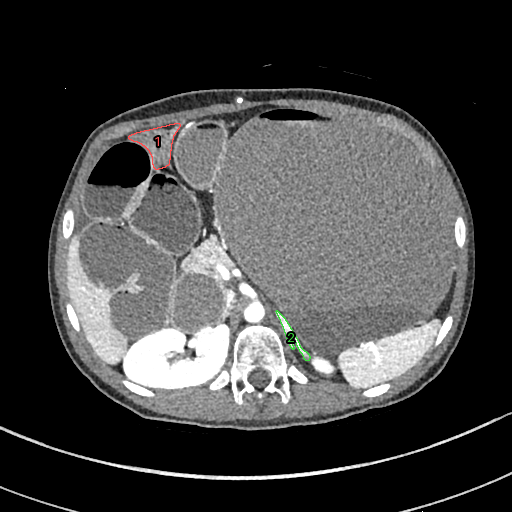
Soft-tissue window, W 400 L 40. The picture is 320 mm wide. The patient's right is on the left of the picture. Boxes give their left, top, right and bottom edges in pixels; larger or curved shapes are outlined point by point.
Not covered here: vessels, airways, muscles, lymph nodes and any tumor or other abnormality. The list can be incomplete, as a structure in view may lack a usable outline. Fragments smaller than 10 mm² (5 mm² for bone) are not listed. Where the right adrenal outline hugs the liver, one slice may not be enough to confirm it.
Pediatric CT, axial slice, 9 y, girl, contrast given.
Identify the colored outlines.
1: large intestine
2: left adrenal gland
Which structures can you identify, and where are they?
| Organ or tissue | Where |
|---|---|
| Liver | outline (75, 235) (78, 240) (77, 256) (83, 274) (92, 286) (107, 290) (106, 306) (109, 318) (113, 327) (126, 341) (123, 356) (117, 363) (108, 363) (96, 353) (84, 331) (68, 291) (67, 260) (70, 245) |
| Small intestine | outline (122, 141) (144, 148) (153, 170) (170, 174) (182, 183) (194, 196) (200, 215) (199, 235) (177, 261) (169, 305) (170, 324) (133, 340) (114, 324) (108, 307) (109, 290) (93, 284) (80, 261) (80, 204) (84, 181) (103, 152) |
| Right kidney | outline (220, 324) (226, 325) (229, 331) (226, 358) (219, 371) (205, 383) (179, 388) (154, 388) (140, 385) (126, 375) (122, 366) (124, 356) (139, 340) (166, 329) (176, 330) (185, 337) (185, 343) (169, 349) (164, 359) (169, 364) (186, 363) (196, 359) (196, 346) (201, 337) |
| Large intestine | outline (174, 123) (179, 123) (180, 126) (173, 136) (169, 164) (165, 167) (155, 169) (153, 167) (152, 157) (149, 151) (140, 143) (129, 139) (128, 136) (136, 132) |
| Duodenum | outline (189, 270) (206, 273) (216, 280) (223, 293) (224, 309) (220, 318) (212, 325) (192, 333) (185, 333) (174, 326) (171, 318) (171, 306) (176, 281) (181, 274); outline (203, 121) (215, 121) (223, 125) (227, 131) (227, 142) (212, 184) (204, 189) (197, 189) (191, 186) (178, 170) (174, 160) (174, 146) (184, 131) (192, 125) |
| Pancreas | outline (212, 235) (217, 236) (220, 245) (233, 262) (234, 268) (232, 270) (223, 264) (218, 263) (215, 266) (220, 275) (219, 277) (200, 269) (185, 269) (181, 264) (184, 258) (204, 240) |
| Stomach | outline (280, 107) (336, 114) (390, 130) (411, 143) (436, 175) (451, 208) (454, 261) (445, 294) (420, 323) (339, 351) (311, 349) (228, 249) (213, 204) (214, 190) (228, 147) (246, 122) |
| Spinal canal | left=249, top=368, right=269, bottom=388 |
| Left adrenal gland | outline (276, 310) (287, 321) (295, 334) (300, 346) (309, 354) (309, 360) (305, 360) (303, 358) (295, 342) (292, 344) (294, 348) (292, 349) (290, 347) (283, 327) (275, 311) |
| Left kidney | left=311, top=356, right=336, bottom=374 |
| Spleen | outline (435, 319) (440, 321) (437, 334) (424, 354) (405, 372) (363, 388) (353, 386) (346, 379) (338, 363) (338, 358) (343, 351) (352, 348) (367, 348) (388, 336) (417, 328) |
| Skeleton | left=62, top=211, right=73, bottom=237; left=66, top=304, right=79, bottom=330; left=123, top=380, right=153, bottom=396; outline (250, 326) (263, 326) (271, 329) (281, 342) (286, 370) (293, 366) (306, 378) (305, 383) (300, 383) (290, 375) (287, 376) (289, 397) (285, 403) (277, 391) (266, 391) (265, 388) (272, 379) (271, 372) (258, 365) (247, 373) (246, 378) (253, 387) (253, 391) (245, 391) (241, 395) (241, 403) (238, 403) (234, 398) (230, 378) (220, 388) (214, 390) (210, 388) (210, 385) (224, 370) (230, 377) (232, 375) (236, 340) (239, 334); left=364, top=384, right=389, bottom=397; left=436, top=317, right=452, bottom=344; left=455, top=218, right=465, bottom=246 |
| Outer skin contour | outline (217, 88) (317, 88) (373, 98) (411, 115) (445, 153) (461, 183) (471, 212) (475, 248) (473, 291) (463, 331) (449, 359) (438, 374) (411, 397) (387, 407) (319, 425) (256, 431) (194, 427) (152, 421) (134, 414) (104, 394) (71, 359) (52, 312) (48, 244) (60, 197) (83, 145) (99, 126) (127, 110) (183, 92) |